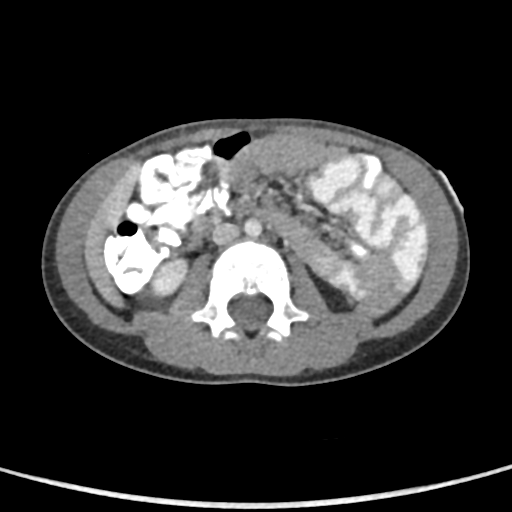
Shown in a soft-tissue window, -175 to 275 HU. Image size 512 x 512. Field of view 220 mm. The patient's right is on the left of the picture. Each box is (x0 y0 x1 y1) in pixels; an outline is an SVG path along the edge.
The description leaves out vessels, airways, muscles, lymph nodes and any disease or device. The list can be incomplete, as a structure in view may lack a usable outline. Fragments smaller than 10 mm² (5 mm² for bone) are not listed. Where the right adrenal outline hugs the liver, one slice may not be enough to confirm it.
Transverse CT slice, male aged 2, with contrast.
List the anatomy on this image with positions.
- Liver: outline M140 160L139 172L129 197L117 221L107 232L102 249L105 269L125 304L124 308H118L109 303L99 293L88 275L85 263V236L93 217L108 194Z
- Small bowel: outline M239 129L292 134L376 156L383 170L413 197L427 220V256L423 271L412 289L408 293L396 289L365 297L350 307L344 294L315 275L286 238L278 235L270 223L252 215L254 208L261 207L307 222L319 230L323 243L337 256L358 264V258L344 240L356 241L359 238L356 228L306 194L304 177L317 172L316 167L301 169L289 177L276 171L261 173L232 190L228 197L237 204L236 216H216L204 247L184 256L174 257L189 234L185 223H142L123 214L134 201L154 207L174 198V192L184 182L175 161V154L180 149L200 148Z
- Large bowel: outline M123 219L143 225H185L187 228L183 243L175 249L172 257L161 262L149 280L133 294H127L120 289L111 277L104 258L108 235Z; (138 153 181 206); outline M396 291L403 292L404 296L402 300L398 304L380 315L375 317H369L354 310L355 307L364 300Z
- Right kidney: (152 258 187 296)
- Bone: outline M242 242L263 244L278 254L287 273L291 303L308 315L304 320L291 321L289 334L283 335L280 340L268 335L275 330L267 324L274 306L272 300L259 290L252 294L241 291L228 300L226 310L234 324L224 328L216 337L207 322L194 321L191 317L208 302L210 282L217 260L228 248Z
- Body surface (skin): outline M264 118H307L352 126L410 149L445 176L461 205L469 246L465 290L448 322L422 346L387 365L336 381L300 386L197 384L165 379L116 363L81 342L55 313L42 278L45 233L54 210L69 188L103 158L155 132L204 120Z